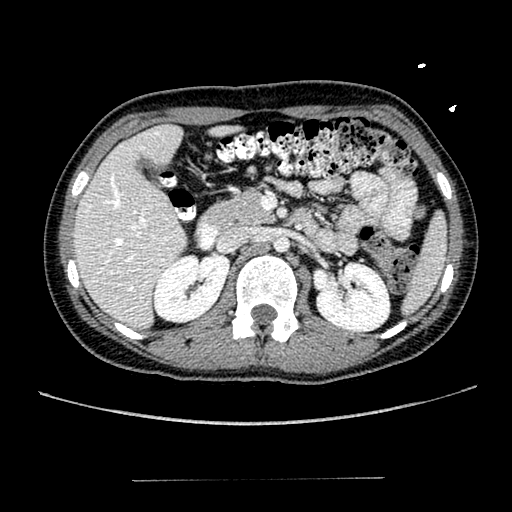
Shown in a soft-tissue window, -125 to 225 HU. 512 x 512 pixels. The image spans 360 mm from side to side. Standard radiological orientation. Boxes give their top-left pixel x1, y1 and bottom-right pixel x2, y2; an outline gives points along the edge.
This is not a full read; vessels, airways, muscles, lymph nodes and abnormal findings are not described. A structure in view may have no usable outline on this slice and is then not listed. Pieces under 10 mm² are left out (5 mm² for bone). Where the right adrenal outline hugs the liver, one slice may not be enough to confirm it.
CT, axial slice, male aged 15, IV and oral contrast given.
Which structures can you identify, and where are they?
[{"structure": "spinal canal", "location": ["x1=250 y1=304 x2=277 y2=324"]},
{"structure": "liver", "location": ["outline [161, 124, 182, 128, 181, 138, 171, 158, 162, 165, 141, 154, 134, 166, 166, 194, 185, 234, 186, 245, 157, 278, 151, 298, 152, 323, 139, 329, 111, 316, 89, 293, 76, 263, 74, 223, 90, 182, 110, 152, 128, 138]", "x1=207 y1=125 x2=242 y2=136"]},
{"structure": "spleen", "location": ["outline [438, 209, 443, 213, 446, 224, 446, 253, 443, 266, 428, 298, 415, 311, 404, 316, 402, 314, 404, 298, 414, 275, 430, 223]"]},
{"structure": "pancreas", "location": ["x1=210 y1=193 x2=271 y2=227"]},
{"structure": "duodenum", "location": ["x1=195 y1=216 x2=221 y2=250"]},
{"structure": "small intestine", "location": ["outline [267, 176, 283, 180, 294, 180, 299, 182, 301, 184, 300, 196, 294, 196, 279, 187, 264, 181, 264, 178]", "outline [381, 166, 403, 174, 417, 188, 417, 212, 411, 219, 409, 235, 399, 239, 387, 235, 377, 225, 366, 224, 356, 234, 356, 249, 352, 254, 320, 248, 293, 214, 297, 210, 308, 209, 321, 227, 332, 230, 344, 207, 357, 203, 350, 188, 351, 175, 358, 170, 377, 173]", "x1=307 y1=177 x2=343 y2=194"]},
{"structure": "large intestine", "location": ["outline [162, 170, 173, 170, 177, 179, 193, 194, 197, 202, 198, 212, 196, 217, 191, 221, 185, 223, 180, 219, 169, 195, 158, 184, 156, 180, 156, 174]", "outline [345, 115, 366, 116, 402, 137, 420, 165, 419, 176, 415, 179, 400, 167, 381, 161, 329, 177, 284, 176, 277, 171, 278, 160, 273, 155, 242, 163, 226, 163, 216, 156, 215, 144, 220, 138, 242, 131, 260, 131, 273, 120]", "outline [365, 227, 373, 227, 376, 235, 382, 234, 386, 236, 393, 246, 403, 247, 410, 242, 419, 243, 419, 251, 413, 271, 402, 293, 395, 294, 390, 291, 385, 274, 366, 253, 360, 243, 359, 235]"]},
{"structure": "right kidney", "location": ["outline [190, 254, 200, 260, 210, 254, 226, 257, 229, 260, 227, 276, 217, 299, 202, 315, 184, 323, 169, 321, 155, 311, 156, 285, 162, 274, 175, 261]"]},
{"structure": "left kidney", "location": ["outline [350, 262, 357, 262, 374, 270, 387, 289, 389, 314, 385, 322, 374, 329, 366, 331, 343, 329, 326, 319, 316, 305, 318, 292, 313, 282, 314, 269, 325, 270, 345, 297, 354, 292, 358, 286, 344, 272, 346, 265]"]},
{"structure": "bones", "location": ["x1=67 y1=260 x2=78 y2=287", "outline [81, 172, 84, 172, 88, 176, 88, 178, 81, 191, 74, 195, 72, 193, 72, 188, 74, 182]", "outline [117, 323, 120, 323, 131, 329, 139, 334, 141, 337, 138, 339, 128, 337, 116, 327, 115, 325]", "outline [265, 255, 279, 258, 291, 269, 296, 284, 293, 314, 297, 328, 284, 341, 276, 340, 272, 332, 277, 311, 268, 303, 259, 303, 250, 310, 253, 320, 250, 329, 253, 333, 250, 336, 235, 339, 232, 322, 237, 316, 238, 276, 248, 262]", "x1=381 y1=322 x2=406 y2=337", "outline [439, 173, 441, 173, 444, 176, 449, 184, 449, 188, 451, 190, 451, 196, 449, 198, 444, 195, 440, 187, 437, 175]", "outline [450, 264, 453, 270, 452, 279, 447, 288, 444, 291, 442, 291, 440, 289, 442, 279, 446, 268]"]},
{"structure": "skin surface", "location": ["outline [292, 80, 339, 80, 386, 90, 419, 114, 449, 154, 467, 186, 478, 240, 471, 290, 454, 323, 439, 340, 410, 361, 349, 381, 315, 387, 269, 381, 238, 381, 231, 385, 180, 381, 122, 369, 89, 353, 61, 319, 48, 290, 44, 271, 44, 229, 48, 208, 60, 175, 80, 143, 111, 110, 143, 94, 191, 86, 245, 86]"]}]